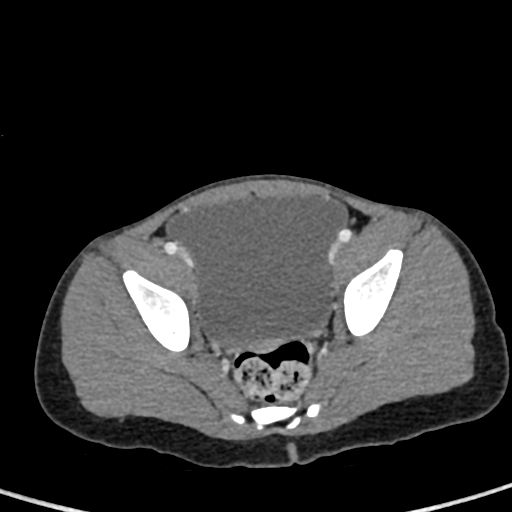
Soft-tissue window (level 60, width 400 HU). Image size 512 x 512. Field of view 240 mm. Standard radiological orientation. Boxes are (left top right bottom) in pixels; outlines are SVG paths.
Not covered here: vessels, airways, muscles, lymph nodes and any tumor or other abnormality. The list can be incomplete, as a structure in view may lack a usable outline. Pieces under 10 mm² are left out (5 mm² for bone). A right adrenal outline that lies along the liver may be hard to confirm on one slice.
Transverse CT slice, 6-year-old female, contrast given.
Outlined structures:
[{"structure": "urinary bladder", "location": ["outline M266 193L327 195L347 208L346 222L328 251L332 303L327 322L322 331L312 337H289L243 345L215 344L202 325L193 259L170 238L166 223L175 213L191 206Z"]},
{"structure": "rectum", "location": ["outline M294 339L309 341L315 351L311 378L302 394L296 400L282 404H260L248 400L232 373L231 357L244 349H268Z"]},
{"structure": "bones", "location": ["outline M128 270H133L148 281L173 292L183 301L188 313L189 337L187 345L182 350L168 349L149 330L124 283L123 275Z", "(232 414 243 423)", "outline M271 406L295 408V411L287 417L263 424L259 429L258 424L251 413L254 410Z", "(288 418 299 428)", "(307 404 319 416)", "outline M391 249L399 250L402 253V260L388 304L383 315L370 331L360 336L355 335L350 331L345 318L344 294L346 288L357 275L378 262Z"]},
{"structure": "skin surface", "location": ["outline M254 174L293 175L325 182L372 200L421 210L454 232L477 261L489 287L499 323L510 342V388L500 401L489 412L467 423L390 445L357 449L302 465L261 472L213 470L152 451L107 447L77 437L56 424L38 399L34 363L46 309L69 264L97 237L139 220L196 188Z"]}]